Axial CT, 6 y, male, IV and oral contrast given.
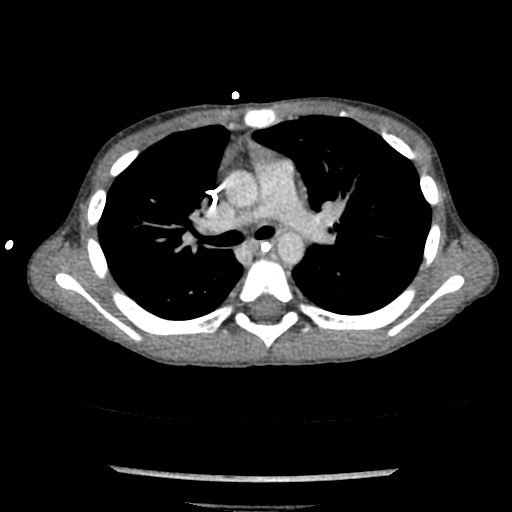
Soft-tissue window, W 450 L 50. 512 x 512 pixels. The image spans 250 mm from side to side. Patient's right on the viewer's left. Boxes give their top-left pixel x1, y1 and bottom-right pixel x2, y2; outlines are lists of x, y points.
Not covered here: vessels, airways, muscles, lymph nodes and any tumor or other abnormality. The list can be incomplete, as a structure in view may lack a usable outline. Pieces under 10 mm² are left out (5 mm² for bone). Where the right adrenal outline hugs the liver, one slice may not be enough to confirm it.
Structures:
Vertebral canal: x1=248 y1=294 x2=284 y2=324. The right lung is at outline [206, 126, 222, 126, 229, 133, 212, 188, 203, 192, 199, 205, 186, 215, 190, 228, 181, 219, 177, 223, 155, 223, 138, 215, 135, 216, 140, 222, 134, 227, 180, 228, 184, 231, 180, 243, 172, 250, 174, 254, 187, 247, 193, 255, 201, 246, 207, 250, 230, 250, 241, 265, 241, 274, 224, 299, 207, 313, 189, 319, 169, 319, 143, 307, 119, 285, 100, 243, 98, 225, 114, 181, 143, 152, 171, 134]; x1=199 y1=231 x2=241 y2=245. Left lung: outline [304, 116, 349, 118, 378, 135, 411, 163, 419, 179, 421, 194, 429, 205, 429, 229, 415, 274, 389, 302, 372, 311, 337, 313, 326, 309, 308, 298, 292, 275, 309, 248, 332, 246, 336, 242, 338, 233, 334, 227, 340, 222, 358, 181, 356, 175, 344, 193, 338, 190, 333, 199, 326, 199, 316, 210, 310, 203, 308, 188, 294, 160, 253, 137, 257, 130]. Heart: outline [250, 142, 257, 142, 291, 159, 305, 187, 301, 211, 285, 231, 279, 232, 272, 224, 265, 223, 247, 228, 220, 228, 211, 225, 204, 216, 202, 198, 206, 189, 227, 170, 238, 165, 238, 158]. The thymus is at outline [246, 131, 249, 131, 250, 134, 239, 147, 235, 157, 235, 165, 228, 167, 226, 166, 222, 161, 224, 152, 233, 140]. Esophagus at x1=258 y1=239 x2=274 y2=254. The bone is at outline [59, 273, 65, 273, 72, 277, 94, 301, 110, 315, 133, 330, 140, 337, 140, 339, 135, 340, 128, 335, 112, 321, 109, 320, 80, 293, 71, 289, 63, 288, 55, 279, 56, 275]; x1=87 y1=191 x2=105 y2=223; x1=87 y1=240 x2=106 y2=277; x1=110 y1=150 x2=137 y2=175; outline [117, 294, 127, 297, 150, 314, 169, 321, 192, 320, 222, 308, 230, 308, 231, 310, 212, 331, 162, 335, 145, 331, 130, 320, 117, 306, 114, 299]; outline [290, 312, 295, 313, 297, 319, 294, 323, 276, 337, 268, 346, 259, 336, 242, 327, 238, 324, 236, 320, 236, 315, 242, 313, 253, 324, 277, 325, 281, 323, 283, 317]; x1=240 y1=260 x2=291 y2=301; x1=245 y1=109 x2=274 y2=127; outline [406, 291, 410, 291, 412, 293, 412, 297, 403, 311, 389, 323, 374, 329, 348, 330, 320, 327, 302, 310, 301, 307, 302, 305, 310, 306, 339, 315, 359, 316, 375, 312, 385, 307]; x1=340 y1=110 x2=348 y2=115; x1=383 y1=132 x2=415 y2=157; outline [454, 275, 460, 275, 463, 278, 463, 283, 458, 289, 452, 292, 444, 293, 436, 298, 424, 310, 394, 335, 390, 335, 388, 333, 392, 328, 411, 316, 450, 277]; x1=420 y1=176 x2=438 y2=203; x1=424 y1=226 x2=440 y2=263. Body surface (skin): outline [296, 98, 341, 98, 373, 104, 403, 116, 425, 133, 437, 153, 459, 215, 495, 258, 497, 277, 482, 297, 442, 327, 378, 357, 317, 365, 196, 367, 169, 365, 139, 355, 65, 317, 34, 294, 28, 281, 28, 264, 34, 251, 65, 218, 94, 158, 115, 134, 155, 114, 186, 106, 214, 105, 232, 100, 270, 103].